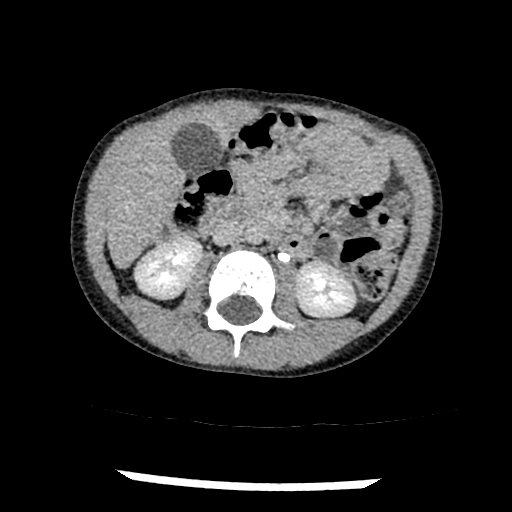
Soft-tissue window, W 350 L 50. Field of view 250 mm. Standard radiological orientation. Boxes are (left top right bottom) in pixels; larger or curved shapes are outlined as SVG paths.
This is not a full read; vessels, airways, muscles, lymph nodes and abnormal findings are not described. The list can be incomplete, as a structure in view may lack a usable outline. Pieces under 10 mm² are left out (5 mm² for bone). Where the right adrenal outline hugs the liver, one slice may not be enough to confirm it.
Axial CT, 4-year-old male, IV contrast given.
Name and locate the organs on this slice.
| Organ or tissue | Where |
|---|---|
| Liver | outline M220 106L251 107L261 111L233 131L225 146L214 126L200 119L186 122L174 131L168 150L173 164L185 176L181 189L161 229L126 267H118L108 244L107 210L112 186L126 158L158 128L188 114Z |
| Right kidney | outline M180 235L190 236L198 241L203 255L178 296L171 299L150 297L137 285L133 276L134 268L138 260L146 253Z |
| Large intestine | outline M218 168L226 169L231 174L233 189L219 208L210 216L208 221L209 232L199 238L187 233H179L153 246L152 242L170 219L187 178L200 176Z; (227 111 281 155); (350 251 398 305); (388 189 412 226) |
| Gallbladder | (170 122 222 174) |
| Duodenum | outline M232 202H240L251 207L254 213L253 217L251 219H231L223 221L215 227H213L210 222L212 217L221 208Z; (266 229 283 245) |
| Small intestine | outline M281 110L329 120L373 139L384 148L391 165L390 177L385 184V202L407 230L401 247L368 253L353 261L347 273L323 259L300 262L280 250L285 239L280 229L269 227L263 231L255 224V211L250 205L238 200L225 202L235 188L234 176L224 165L226 159L238 155L254 158L274 149L282 136L278 120Z |
| Left kidney | outline M314 260H320L336 267L352 285L356 300L354 307L348 313L321 318L307 315L299 307L295 289L296 273L301 266Z |
| Bones | outline M238 250L256 253L269 264L275 283L270 309L277 318L293 327L273 324L265 332L246 331L241 336L236 356L233 334L227 329H212L208 325L206 312L212 299L209 287L214 270L224 256Z with a hole M238 289L242 293L253 296L263 309L258 319L241 326L227 322L215 309L220 300Z |
| Skin surface | outline M214 88H249L335 100L401 124L416 134L427 148L437 172L442 197L441 233L433 271L422 296L408 316L378 346L355 361L329 371L297 377H264L197 369L153 355L124 339L98 316L86 299L72 263L70 227L78 181L92 150L122 120L174 98Z |